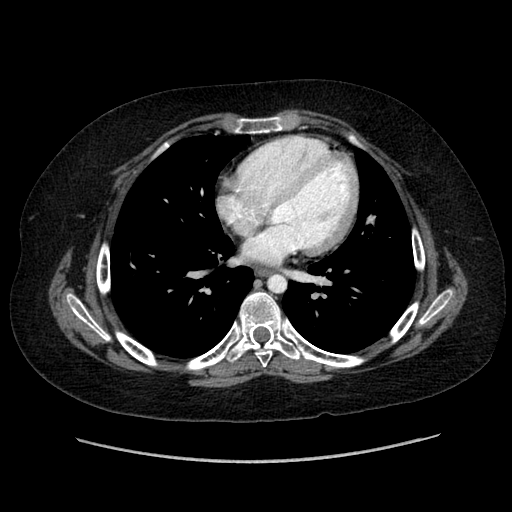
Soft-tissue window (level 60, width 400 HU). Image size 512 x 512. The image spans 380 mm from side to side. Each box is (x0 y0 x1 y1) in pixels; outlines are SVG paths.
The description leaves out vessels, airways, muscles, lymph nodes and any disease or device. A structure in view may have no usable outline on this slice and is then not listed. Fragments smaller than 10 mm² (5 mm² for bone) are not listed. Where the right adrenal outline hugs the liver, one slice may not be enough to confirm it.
Pediatric CT, axial slice, 13 y, female, IV and oral contrast given.
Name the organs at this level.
Spinal canal, right lung, left lung, heart, esophagus, right breast and left breast.
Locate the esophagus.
At (254 267 272 277).
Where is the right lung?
Outline M208 134L246 136L249 139L220 170L213 188L215 213L224 235L233 244V252L226 259L218 253L216 265L189 269L183 277L199 280L223 267L245 266L252 271L253 280L231 326L212 347L191 357H174L145 345L119 315L112 300V238L122 205L140 175L180 140Z with a hole M204 285L212 290L209 296L197 290Z; 119.5 cm².
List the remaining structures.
Spinal canal: (254 327 269 342)
Left lung: outline M357 150H362L382 168L399 197L409 224L415 281L405 308L381 337L356 351L336 353L304 337L284 311L282 299L289 282L314 284L320 288L334 284L325 275L310 273L308 269L311 264L332 254L356 223L360 203Z with a hole M371 212L377 217L374 227L364 225L365 217Z with a hole M313 291H323L328 296L324 300H312L309 295Z; 76.2 cm²
Heart: outline M294 132L326 136L350 149L357 169L358 201L353 226L334 249L306 266L281 268L257 263L238 251L219 219L215 187L223 168L238 154L266 138Z; 86.5 cm²
Right breast: outline M210 85L222 89L223 105L219 110L181 121L116 165L106 166L99 162L82 140L84 130L93 121L128 102L167 90Z; 31.9 cm²
Left breast: outline M323 81L370 88L411 108L449 147L451 157L447 167L430 175L416 173L348 122L316 111L309 95L312 87Z; 35.8 cm²
Bones: outline M68 292H71L78 299L89 316L107 334L109 339H105L102 337L73 311L72 308L66 302V294Z; (96 246 109 292); outline M118 332L134 340L149 350L153 356L155 364L150 365L144 363L133 356L118 339Z; (151 143 168 159); outline M258 292L269 295L277 305L278 331L286 342L291 344L293 341L282 327L287 320L294 330L313 346L332 354L353 356L361 361L350 366H332L307 359L299 348L297 358L290 357L279 349L269 348L271 355L266 363L269 367H266L256 354V350L250 347L243 350L232 363L223 357L210 365L198 369L190 368V362L216 346L232 329L234 323L239 328L242 326L241 307L249 296Z with a hole M259 326L267 328L270 332L269 338L260 344L253 338V331Z; (234 114 282 133); (350 136 362 147); outline M415 303L417 304V310L412 322L406 331L398 339L394 341L393 336L391 334L392 328L402 315Z; (412 228 424 268); outline M449 288L453 290L452 296L427 321L424 323H420V320L428 310V307L434 303L444 290H447Z
Skin surface: outline M297 79L348 82L402 102L440 135L469 175L497 237L505 279L503 318L485 364L454 387L418 401L342 415L250 423L164 421L121 415L75 399L44 379L25 358L14 336L10 320V292L20 259L22 211L36 181L52 159L73 136L96 118L150 94L194 86Z